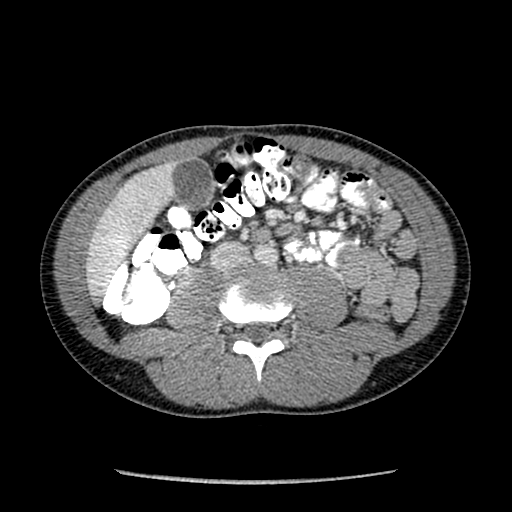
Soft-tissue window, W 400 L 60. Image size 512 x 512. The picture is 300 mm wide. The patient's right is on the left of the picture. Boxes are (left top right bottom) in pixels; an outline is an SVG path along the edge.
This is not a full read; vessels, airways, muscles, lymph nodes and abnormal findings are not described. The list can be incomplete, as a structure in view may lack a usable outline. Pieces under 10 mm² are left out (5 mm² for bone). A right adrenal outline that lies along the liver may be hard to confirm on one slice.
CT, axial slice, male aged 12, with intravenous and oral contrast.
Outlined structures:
Liver: outline M171 161V199L151 219L120 262L96 305L88 288L85 266L90 240L101 214L130 178L142 170Z. Large intestine: outline M255 136L274 138L284 145L286 152L278 164L289 178V191L278 200L266 196L263 206H255L252 216H243L237 229L226 226L218 241L210 243L200 239V256L189 260L185 267L173 274L169 301L158 318L133 325L106 311L103 303L108 287L146 230L156 223L165 231L183 230L191 225L196 213L215 200L221 190L214 180V169L218 164L229 162L238 174L249 170L264 172L253 157Z; (293 154 311 175); (354 303 391 322). Small intestine at (167 207 189 229); outline M249 136H251L252 139L250 150L251 163L247 167L238 170L235 168L234 163L232 161L220 158L216 155V152L219 149H225L230 152L234 145Z; (280 154 296 177); outline M314 165L321 169L335 168L341 174L358 169L372 175L391 198V207L399 214L401 227L413 232L416 239L413 255L402 257L391 250L389 252L395 266L414 268L419 275V285L414 292L415 308L406 320L399 322L394 319L388 298L379 302L362 300L360 288H348L333 267L298 263L284 254L282 243L285 239L314 229L356 233L366 244L372 243L373 229L352 221L343 208L316 212L285 203Z. Gallbladder at (172 158 212 208). Bones at outline M233 287H237L239 296L245 304H257L261 307H273L276 304L281 303L289 306V312L284 317L276 321H251L246 323H236L231 321L222 313L220 310V305L227 299L228 292Z; outline M239 340L250 342L258 348L267 342L272 340H278L282 343L283 347L280 350L271 353L264 360L261 368L260 377H258L251 358L247 354L238 353L233 349L234 344Z. The skin surface is at outline M213 124H311L342 130L399 156L441 193L456 215L467 243L469 292L453 335L421 372L386 395L343 411L316 415L258 413L200 419L163 413L130 401L101 384L74 360L50 323L40 286L42 247L54 216L85 177L121 151L169 130Z.